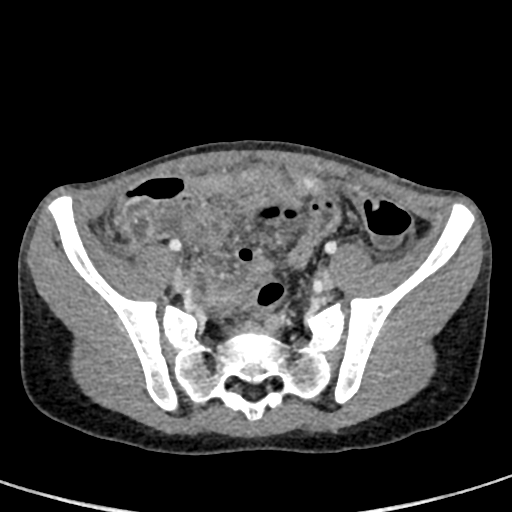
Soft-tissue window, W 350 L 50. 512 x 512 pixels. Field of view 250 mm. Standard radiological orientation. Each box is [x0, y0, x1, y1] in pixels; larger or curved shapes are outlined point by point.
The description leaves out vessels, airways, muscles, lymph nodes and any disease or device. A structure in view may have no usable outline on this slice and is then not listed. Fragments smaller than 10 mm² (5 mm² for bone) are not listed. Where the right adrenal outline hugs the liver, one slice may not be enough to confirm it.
Transverse CT slice, male, 9 years old, with contrast.
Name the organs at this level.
Small intestine and large intestine.
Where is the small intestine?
Outline 252,162 313,172 325,180 327,188 309,199 305,217 300,222 283,228 240,225 231,230 214,251 197,251 168,233 166,225 170,217 190,195 185,176 188,172 with a hole 220,192 235,200 232,210 219,210 208,203 206,199 210,195; outline 244,247 255,248 268,254 276,263 275,271 269,279 259,283 243,299 240,306 242,317 238,322 232,324 217,323 211,320 197,303 189,282 205,275 213,276 224,282 239,280 244,275 245,267 238,258 237,251.
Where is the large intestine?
Outline 166,175 179,176 184,180 187,186 184,202 172,210 158,232 143,247 127,255 118,253 112,247 105,227 105,215 109,205 120,193 138,181 149,176; [243, 280, 286, 319]; outline 321,196 332,197 341,209 343,218 340,224 318,244 303,267 300,269 289,267 281,260 302,235 306,225 309,204 314,199; outline 349,184 377,192 403,206 411,214 415,225 414,233 410,243 404,249 388,251 372,242 360,213 343,191.
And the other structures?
Skeleton: outline 62,196 71,198 79,238 98,274 126,299 151,301 156,305 160,352 176,397 173,409 161,407 152,398 146,386 140,359 116,311 69,260 56,221 48,208; outline 338,303 343,316 340,337 332,348 321,352 329,366 329,378 311,397 284,393 278,404 272,407 267,403 261,416 253,419 242,410 226,405 219,396 195,401 176,376 176,357 180,349 165,333 163,319 167,306 195,319 193,336 204,348 217,352 234,337 252,333 266,335 290,351 310,345 313,332 308,318 with a hole 231,374 255,381 278,374 285,385 281,392 270,393 251,404 223,389 223,381; outline 455,204 464,206 473,216 470,227 450,257 392,307 371,347 357,390 344,402 337,401 335,390 346,349 351,301 355,298 383,296 407,280 433,250
Outer skin contour: outline 235,140 272,140 320,148 420,184 458,192 477,206 491,243 487,328 477,383 466,404 452,418 405,439 367,449 333,453 242,451 172,455 92,437 48,417 31,402 22,383 19,365 17,264 24,231 41,200 60,186 103,178 188,147